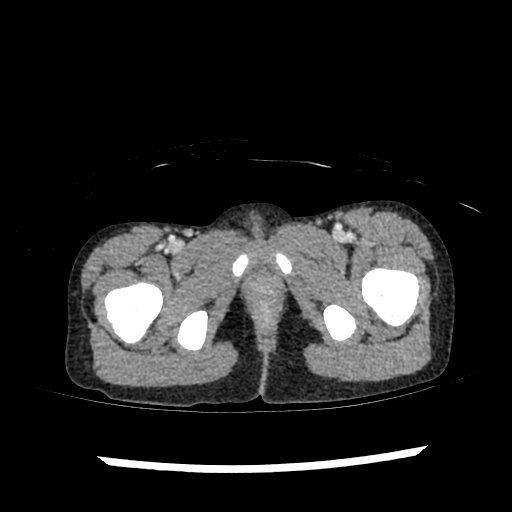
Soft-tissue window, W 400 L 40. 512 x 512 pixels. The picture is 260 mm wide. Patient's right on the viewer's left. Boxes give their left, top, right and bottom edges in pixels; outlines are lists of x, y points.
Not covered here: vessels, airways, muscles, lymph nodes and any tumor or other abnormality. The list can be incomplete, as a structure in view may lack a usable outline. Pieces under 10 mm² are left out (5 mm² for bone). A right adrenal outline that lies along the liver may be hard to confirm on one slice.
Transverse CT slice, 5 y, girl, contrast-enhanced.
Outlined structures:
Left proximal femur: outline (377, 267) (411, 272) (418, 280) (418, 291) (411, 315) (401, 325) (392, 326) (386, 323) (362, 297) (362, 280) (367, 272)
Other bones: outline (138, 283) (149, 283) (157, 287) (162, 294) (162, 306) (143, 335) (132, 343) (123, 340) (114, 331) (107, 317) (104, 300) (112, 290); left=177, top=310, right=207, bottom=350; left=232, top=255, right=247, bottom=276; left=276, top=254, right=291, bottom=273; left=323, top=304, right=355, bottom=340
Skin surface: outline (375, 200) (395, 201) (416, 210) (433, 226) (447, 251) (454, 286) (453, 336) (447, 363) (435, 378) (390, 393) (330, 403) (276, 405) (248, 402) (163, 407) (111, 399) (80, 387) (68, 373) (65, 349) (70, 274) (82, 247) (100, 230) (134, 221) (202, 224) (229, 208) (247, 203) (272, 204) (294, 214) (307, 215) (344, 204)